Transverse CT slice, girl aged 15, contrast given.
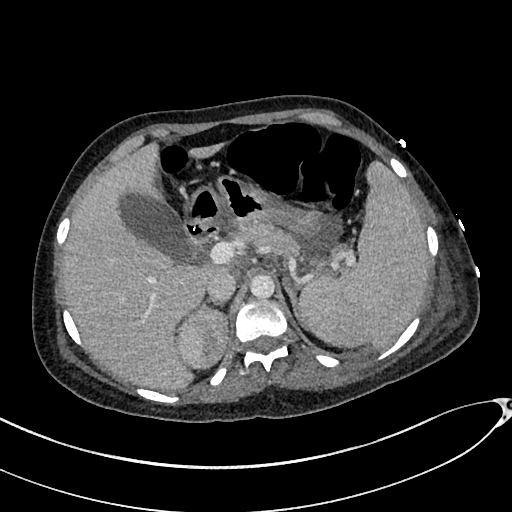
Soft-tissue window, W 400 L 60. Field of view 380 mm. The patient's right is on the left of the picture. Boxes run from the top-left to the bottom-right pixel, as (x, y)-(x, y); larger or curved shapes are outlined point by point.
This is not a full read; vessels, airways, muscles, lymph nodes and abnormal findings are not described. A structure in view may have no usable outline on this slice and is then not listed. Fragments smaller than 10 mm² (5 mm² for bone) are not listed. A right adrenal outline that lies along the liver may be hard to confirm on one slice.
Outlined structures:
Spinal canal at outline (261, 335) (267, 335) (273, 341) (273, 348) (268, 353) (260, 353) (252, 348) (253, 340). Liver: outline (151, 142) (155, 142) (158, 148) (152, 173) (161, 198) (138, 188) (120, 190) (113, 200) (119, 224) (162, 260) (177, 267) (221, 264) (235, 282) (235, 289) (225, 303) (218, 305) (205, 293) (201, 302) (175, 326) (171, 336) (174, 351) (194, 373) (187, 385) (176, 390) (132, 385) (99, 367) (85, 349) (66, 304) (63, 287) (63, 247) (70, 234) (74, 206) (112, 167); outline (223, 142) (225, 143) (215, 153) (205, 158) (194, 157) (190, 155) (188, 152) (189, 150) (194, 148) (204, 148) (215, 144) (220, 144). Gallbladder at outline (125, 191) (147, 194) (165, 204) (179, 217) (195, 248) (196, 255) (192, 262) (173, 263) (128, 231) (118, 217) (115, 205) (117, 196). The spleen is at outline (374, 160) (379, 160) (395, 173) (413, 198) (427, 244) (427, 282) (412, 315) (390, 335) (353, 348) (333, 347) (314, 335) (304, 321) (299, 306) (300, 291) (320, 277) (343, 277) (355, 269) (358, 238) (370, 190) (365, 172). Stomach: outline (220, 174) (237, 176) (277, 198) (325, 212) (326, 219) (321, 234) (308, 240) (262, 221) (228, 226) (188, 219) (182, 212) (186, 197) (199, 184). Pancreas at outline (250, 223) (268, 224) (289, 233) (299, 243) (301, 248) (300, 253) (296, 257) (286, 257) (276, 253) (268, 245) (252, 247) (239, 237) (228, 237) (229, 232) (233, 229). The duodenum is at outline (184, 218) (193, 223) (218, 225) (221, 227) (221, 232) (218, 238) (213, 242) (203, 246) (197, 245) (192, 239) (186, 227) (183, 220). The large intestine is at outline (172, 142) (181, 144) (186, 149) (189, 162) (186, 169) (180, 173) (169, 176) (165, 175) (160, 170) (159, 153) (161, 148) (165, 144); outline (290, 120) (351, 136) (361, 144) (361, 171) (353, 199) (344, 211) (273, 194) (238, 175) (226, 164) (224, 150) (237, 133) (250, 127). Left adrenal gland at outline (287, 277) (290, 277) (292, 281) (293, 288) (296, 294) (296, 305) (298, 314) (302, 323) (308, 331) (299, 323) (295, 316) (292, 309) (292, 302) (283, 286) (282, 278). Right kidney: outline (204, 305) (215, 308) (227, 316) (228, 342) (223, 356) (218, 362) (205, 369) (195, 369) (186, 365) (181, 359) (176, 350) (174, 339) (179, 326) (189, 314). Bones: outline (66, 219) (69, 221) (69, 228) (66, 237) (63, 241) (60, 242) (57, 237) (58, 228) (60, 224); outline (65, 312) (67, 312) (73, 320) (79, 335) (78, 342) (76, 342) (72, 338) (66, 328) (64, 323); outline (139, 390) (149, 390) (157, 392) (165, 396) (175, 398) (175, 400) (157, 401) (149, 399) (141, 395) (139, 393); (211, 368)-(225, 385); outline (244, 307) (250, 307) (248, 312) (251, 315) (255, 313) (268, 314) (273, 318) (276, 316) (275, 311) (277, 309) (285, 319) (286, 325) (284, 331) (278, 335) (269, 335) (262, 333) (252, 339) (245, 341) (241, 340) (236, 333) (236, 319) (240, 310); outline (283, 346) (286, 348) (287, 353) (283, 356) (274, 358) (271, 362) (269, 369) (266, 369) (259, 360) (252, 361) (248, 364) (246, 364) (244, 360) (248, 352) (267, 355); (318, 356)-(337, 366); outline (415, 320) (417, 320) (417, 326) (411, 336) (397, 349) (382, 357) (381, 356) (395, 344) (408, 326); (391, 159)-(405, 176); outline (430, 228) (434, 231) (437, 237) (437, 250) (435, 253) (432, 253) (430, 251) (428, 245) (428, 229). Skin surface: outline (293, 94) (334, 98) (354, 106) (399, 140) (429, 175) (460, 223) (477, 269) (479, 312) (469, 336) (449, 354) (416, 373) (335, 407) (283, 419) (260, 417) (187, 423) (137, 417) (90, 403) (58, 382) (44, 366) (34, 342) (32, 287) (38, 246) (46, 220) (81, 154) (106, 130) (139, 114) (191, 111).